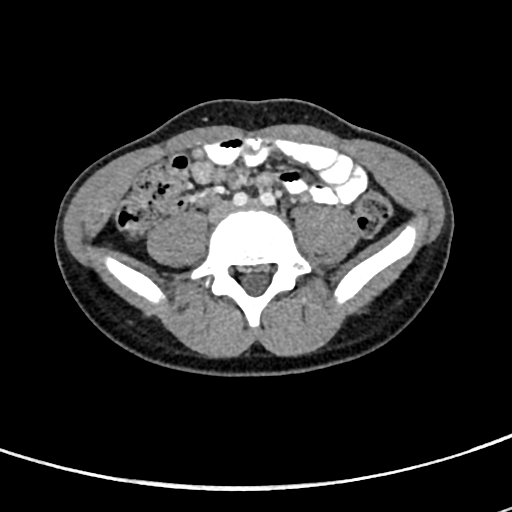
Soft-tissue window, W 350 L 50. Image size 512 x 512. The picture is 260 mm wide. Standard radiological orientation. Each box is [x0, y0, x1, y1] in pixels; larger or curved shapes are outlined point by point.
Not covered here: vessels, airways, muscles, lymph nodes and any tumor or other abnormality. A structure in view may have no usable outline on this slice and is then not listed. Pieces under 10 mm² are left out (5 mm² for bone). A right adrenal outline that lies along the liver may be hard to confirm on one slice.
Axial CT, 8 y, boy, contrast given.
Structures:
| Organ or tissue | Where |
|---|---|
| Small intestine | outline 234,137 277,138 337,150 363,168 367,187 350,205 344,205 292,197 280,185 248,185 246,181 249,178 265,171 293,170 309,183 320,180 311,167 276,153 240,174 236,190 223,182 198,184 191,172 191,151 211,140; [195, 195, 221, 209] |
| Large intestine | outline 174,153 184,153 190,160 185,185 187,207 179,213 155,222 138,238 130,239 124,236 115,222 118,204 137,176 148,165 158,158; [353, 190, 392, 238] |
| Skeleton | outline 108,258 114,259 148,278 159,289 162,297 160,297 155,302 127,286 110,271 106,263; outline 251,210 276,216 291,232 297,252 310,267 308,272 295,277 291,289 277,292 268,301 259,314 256,326 250,325 244,311 231,296 217,295 212,291 213,274 196,278 191,276 207,259 210,240 218,225 232,213 with a hole 268,262 277,263 278,270 269,287 258,297 249,296 227,273 227,268 232,264; outline 408,226 413,228 415,231 415,237 410,250 405,255 373,275 351,297 339,302 335,291 343,278 357,265 390,244 |
| Outer skin contour | outline 273,98 297,99 321,106 354,124 409,146 432,164 447,188 453,209 449,257 435,291 413,321 379,349 346,363 306,373 262,377 208,376 168,369 136,357 91,323 64,282 54,248 56,217 64,195 92,163 192,106 218,99 |